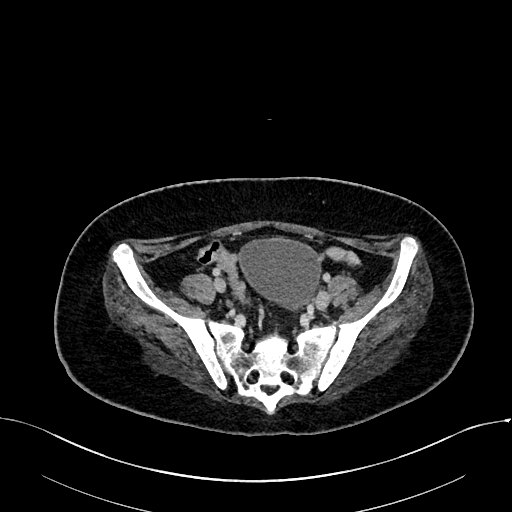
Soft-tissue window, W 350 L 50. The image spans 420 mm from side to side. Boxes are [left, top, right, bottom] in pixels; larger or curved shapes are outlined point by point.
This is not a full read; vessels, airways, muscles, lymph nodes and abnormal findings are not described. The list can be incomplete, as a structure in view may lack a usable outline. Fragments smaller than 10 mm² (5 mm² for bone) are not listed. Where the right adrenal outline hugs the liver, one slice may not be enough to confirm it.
Transverse CT slice, boy aged 15, with contrast.
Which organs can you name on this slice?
Large intestine and urinary bladder.
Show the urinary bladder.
Outline 264,238 297,240 309,245 317,253 320,275 313,296 303,309 288,309 264,298 246,279 238,258 240,249 253,240.
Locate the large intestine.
Outline 212,240 220,241 229,252 236,255 235,268 239,278 245,283 247,287 251,303 249,308 240,304 235,299 230,289 226,273 220,269 216,263 211,262 208,264 202,264 198,261 197,251 206,246; outline 332,245 338,246 345,251 353,251 359,257 361,261 360,264 354,267 346,262 336,262 329,257 322,260 320,253.
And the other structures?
- Bones: outline 121,244 127,246 131,251 143,280 162,303 181,316 198,318 204,321 205,328 213,342 213,351 217,362 226,381 223,389 216,384 210,375 186,331 165,312 145,302 128,285 114,259 114,251; outline 210,322 237,326 243,332 239,346 248,354 260,342 276,337 286,344 287,354 298,358 297,338 300,334 328,326 334,327 335,332 319,363 319,372 311,380 309,390 302,394 294,388 292,393 282,396 270,411 256,397 238,391 234,375 218,353 with a hole 254,368 260,371 260,377 255,384 248,386 243,378 with a hole 283,369 294,376 295,381 290,386 279,378 with a hole 261,384 279,384 280,388 268,396 259,389; outline 408,238 414,240 416,251 401,291 359,331 341,369 329,385 321,390 318,387 320,376 330,356 330,352 338,340 340,325 361,319 383,297 394,276 403,241
- Skin surface: outline 285,176 333,178 390,192 418,204 447,229 465,265 473,301 473,324 459,360 445,379 400,407 336,431 317,435 233,435 169,423 116,407 87,393 70,378 56,349 54,308 66,259 78,237 97,216 133,196 173,184 217,178